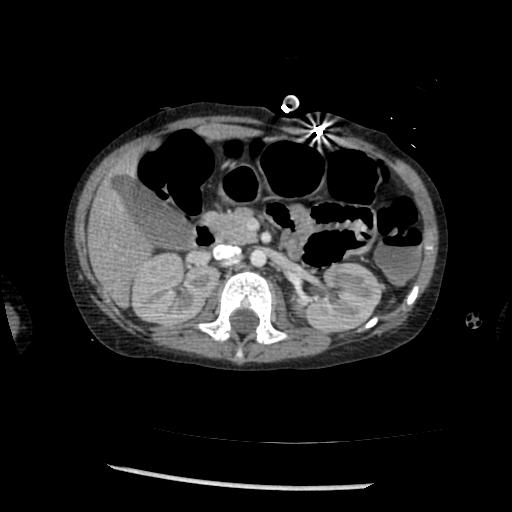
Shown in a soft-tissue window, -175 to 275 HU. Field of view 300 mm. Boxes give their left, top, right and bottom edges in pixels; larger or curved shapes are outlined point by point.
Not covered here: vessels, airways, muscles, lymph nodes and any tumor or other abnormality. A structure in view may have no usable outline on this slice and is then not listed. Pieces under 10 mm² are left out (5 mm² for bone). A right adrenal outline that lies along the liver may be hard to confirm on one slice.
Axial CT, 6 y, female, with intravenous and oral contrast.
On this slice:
Liver: outline (143, 142) (151, 143) (138, 157) (135, 172) (118, 173) (110, 180) (112, 189) (153, 248) (133, 271) (129, 283) (128, 306) (123, 308) (110, 296) (92, 269) (87, 245) (88, 218) (96, 191) (108, 170) (126, 152); left=197, top=123, right=256, bottom=138
Gallbladder: outline (122, 174) (136, 179) (192, 225) (190, 249) (186, 251) (163, 249) (151, 243) (112, 183) (115, 176)
Right kidney: outline (162, 253) (174, 253) (180, 257) (184, 276) (191, 269) (203, 265) (213, 266) (219, 272) (217, 282) (199, 312) (192, 318) (176, 324) (166, 325) (142, 319) (132, 307) (132, 288) (136, 273) (145, 261) with a hole (182, 281) (193, 297) (192, 305) (184, 310) (179, 307) (176, 293) (172, 289)
Large intestine: outline (180, 127) (192, 129) (209, 142) (214, 147) (218, 159) (217, 166) (203, 189) (203, 209) (193, 217) (188, 217) (170, 205) (137, 174) (140, 159) (147, 152) (155, 150); left=221, top=139, right=264, bottom=158; outline (348, 147) (362, 149) (378, 156) (389, 168) (391, 174) (379, 187) (373, 205) (340, 201) (327, 190) (328, 165) (326, 152) (329, 149); outline (406, 191) (412, 194) (417, 204) (416, 224) (422, 237) (422, 254) (415, 275) (398, 287) (388, 280) (374, 258) (379, 239) (375, 211) (382, 204)
Duodenum: left=194, top=222, right=215, bottom=248
Pancreas: left=201, top=207, right=258, bottom=244
Stomach: outline (281, 137) (305, 139) (318, 148) (325, 161) (320, 188) (300, 199) (279, 198) (263, 187) (253, 203) (234, 204) (224, 200) (220, 193) (220, 183) (225, 172) (237, 164) (253, 164) (266, 141)
Spinal canal: left=230, top=308, right=258, bottom=331
Small intestine: outline (266, 200) (303, 203) (308, 206) (322, 200) (331, 200) (366, 206) (373, 211) (373, 244) (363, 253) (348, 254) (340, 261) (321, 268) (294, 261) (279, 246) (281, 228) (272, 223) (262, 210)
Left kidney: outline (337, 263) (355, 263) (367, 269) (379, 284) (380, 298) (370, 315) (355, 327) (342, 331) (320, 330) (308, 321) (306, 311) (312, 303) (335, 303) (339, 299) (340, 291) (329, 286) (324, 280) (325, 270)
Bones: outline (244, 272) (257, 274) (265, 280) (271, 295) (270, 324) (278, 332) (285, 334) (285, 337) (271, 343) (258, 341) (256, 329) (260, 319) (247, 305) (237, 307) (231, 312) (228, 317) (230, 328) (227, 332) (229, 335) (223, 340) (215, 339) (200, 328) (200, 324) (208, 324) (218, 318) (221, 295) (227, 281) (231, 277); left=366, top=318, right=377, bottom=327; left=407, top=286, right=417, bottom=304
Skin surface: outline (4, 288) (10, 288) (17, 293) (23, 301) (29, 315) (31, 321) (31, 333) (29, 338) (25, 342) (20, 342) (14, 336) (12, 331) (10, 320) (8, 318) (8, 314) (6, 311) (6, 306) (1, 297) (1, 290); outline (196, 102) (269, 108) (288, 121) (302, 112) (339, 116) (384, 134) (423, 169) (443, 206) (447, 224) (447, 255) (435, 306) (425, 324) (408, 341) (374, 357) (329, 367) (236, 371) (146, 356) (131, 357) (113, 351) (96, 338) (74, 300) (64, 261) (64, 228) (74, 189) (86, 167) (115, 138) (165, 108)